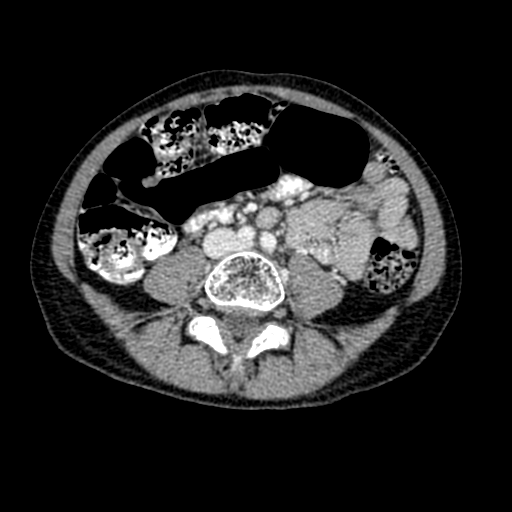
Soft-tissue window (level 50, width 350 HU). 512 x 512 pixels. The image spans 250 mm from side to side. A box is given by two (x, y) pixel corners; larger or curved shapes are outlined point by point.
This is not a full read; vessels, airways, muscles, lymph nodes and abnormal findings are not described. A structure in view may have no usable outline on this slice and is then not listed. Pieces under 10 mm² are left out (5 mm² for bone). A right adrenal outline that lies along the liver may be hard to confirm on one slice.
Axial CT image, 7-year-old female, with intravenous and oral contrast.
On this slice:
[{"structure": "large intestine", "location": ["outline (234, 91) (286, 98) (356, 120) (377, 138) (409, 181) (395, 177) (384, 165) (373, 160) (365, 164) (356, 180) (343, 186) (320, 185) (297, 173) (282, 171) (267, 185) (234, 193) (190, 211) (175, 228) (175, 245) (153, 259) (135, 282) (115, 284) (96, 275) (79, 251) (76, 222) (86, 189) (103, 161) (146, 119) (172, 108)", "outline (411, 188) (415, 191) (423, 215) (424, 231) (419, 263) (411, 279) (403, 287) (391, 294) (382, 295) (367, 288) (363, 281) (372, 243) (374, 238) (379, 237) (404, 249) (410, 249) (414, 245) (418, 230) (406, 214)"]},
{"structure": "small intestine", "location": ["outline (370, 164) (404, 186) (403, 217) (413, 230) (413, 239) (404, 245) (383, 233) (375, 233) (369, 242) (359, 278) (349, 277) (340, 271) (327, 246) (336, 227) (349, 213) (342, 202) (328, 197) (313, 195) (293, 200) (271, 200) (242, 211) (227, 223) (207, 225) (191, 235) (183, 229) (193, 213) (243, 194) (265, 190) (283, 175) (294, 176) (321, 188) (339, 190) (359, 183)"]},
{"structure": "bones", "location": ["outline (201, 316) (210, 317) (215, 321) (215, 325) (218, 329) (218, 334) (221, 343) (225, 349) (224, 353) (216, 350) (208, 343) (198, 339) (194, 334) (190, 332) (191, 322) (194, 319)", "outline (242, 251) (255, 252) (265, 259) (272, 260) (272, 265) (282, 281) (283, 298) (268, 310) (241, 305) (219, 305) (212, 301) (206, 292) (206, 280) (224, 257)", "outline (269, 325) (275, 325) (283, 329) (287, 335) (286, 342) (284, 344) (281, 343) (276, 347) (263, 349) (250, 357) (248, 354) (252, 347) (253, 341)"]},
{"structure": "skin surface", "location": ["outline (218, 69) (293, 73) (338, 86) (397, 128) (436, 175) (449, 200) (459, 235) (461, 288) (453, 315) (438, 343) (429, 356) (409, 373) (324, 406) (284, 410) (226, 409) (181, 401) (114, 381) (69, 358) (52, 341) (34, 294) (30, 255) (38, 220) (58, 179) (87, 141) (118, 114) (169, 84) (193, 74)"]}]